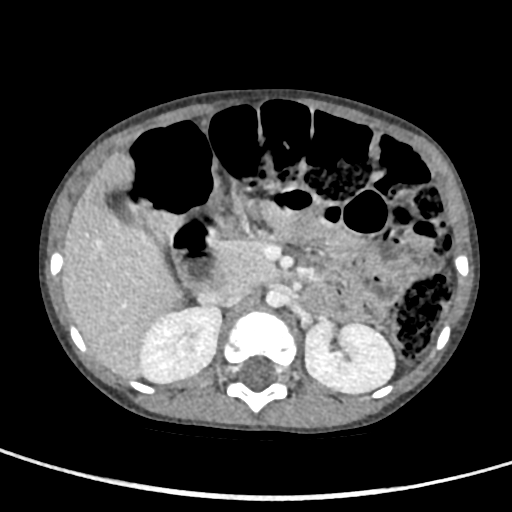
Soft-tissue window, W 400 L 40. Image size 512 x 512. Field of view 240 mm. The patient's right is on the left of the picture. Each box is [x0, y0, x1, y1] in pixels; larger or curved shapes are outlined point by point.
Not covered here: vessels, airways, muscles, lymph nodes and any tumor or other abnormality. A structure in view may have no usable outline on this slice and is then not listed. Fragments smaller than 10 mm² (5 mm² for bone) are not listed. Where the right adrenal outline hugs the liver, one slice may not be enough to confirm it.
Axial CT, 4 y, boy, contrast given.
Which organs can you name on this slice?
Spinal canal, liver, gallbladder, pancreas, duodenum, small intestine, large intestine, right kidney and left kidney.
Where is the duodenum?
Outline 199,210 211,212 218,222 214,242 219,250 220,281 215,288 207,291 191,290 182,283 173,262 170,245 175,229.
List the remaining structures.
Spinal canal: [242, 357, 275, 388]
Liver: outline 116,153 129,160 130,178 124,186 104,187 99,195 101,204 118,223 140,230 153,240 183,292 181,302 146,329 140,345 136,378 115,373 94,354 70,313 62,281 64,245 74,208 98,169
Gallbladder: [101, 188, 135, 225]
Pancreas: [218, 240, 278, 284]
Small intestine: outline 284,186 302,188 327,205 343,204 366,189 376,191 388,203 404,205 417,217 435,226 436,235 429,251 434,258 444,261 443,266 412,276 396,294 385,318 379,323 340,323 309,310 302,300 304,284 296,280 286,281 283,274 313,272 316,267 312,258 322,258 324,251 311,244 296,246 284,243 263,221 251,219 245,206 249,200
Large intestine: outline 270,97 298,99 388,132 411,144 429,166 441,192 453,235 450,253 442,258 432,253 431,245 438,235 432,221 420,217 404,203 388,201 372,187 362,189 341,203 328,203 298,185 247,191 221,171 218,172 221,181 218,201 183,218 165,245 160,246 138,226 136,210 124,192 133,171 126,153 128,144 151,126 185,117 201,120 226,106; outline 433,270 442,270 451,277 454,283 453,296 430,344 412,362 407,362 399,357 392,343 390,313 405,285 416,276
Right kidney: outline 202,306 215,307 221,314 215,351 209,363 192,375 167,383 156,383 146,378 140,367 141,350 150,327 172,312
Left kidney: outline 349,323 363,324 377,331 388,343 394,356 394,368 390,377 380,386 360,393 338,391 324,385 308,373 305,365 306,334 317,324 331,333 327,350 339,351 349,361 350,358 337,340 338,331
Skeleton: [50, 253, 62, 274]; [71, 327, 85, 351]; [131, 381, 153, 393]; outline 256,312 263,312 276,317 285,325 292,337 295,353 293,359 286,366 275,362 262,353 250,355 240,362 231,362 226,358 225,347 227,345 233,348 235,352 239,350 230,341 230,336 236,325 241,319; outline 239,382 251,391 257,393 263,391 272,384 278,383 285,386 286,395 282,398 273,399 267,402 256,412 241,398 237,396 228,395 228,387 231,384; [373, 386, 391, 397]; [437, 327, 449, 349]; [456, 256, 468, 275]
Outer skin contour: outline 220,91 318,93 383,110 428,135 447,155 461,180 473,213 479,248 479,282 471,316 459,343 439,372 405,404 372,424 343,431 304,434 229,431 151,420 119,405 92,384 69,358 52,328 40,289 39,241 46,208 67,170 99,135 115,124 179,98